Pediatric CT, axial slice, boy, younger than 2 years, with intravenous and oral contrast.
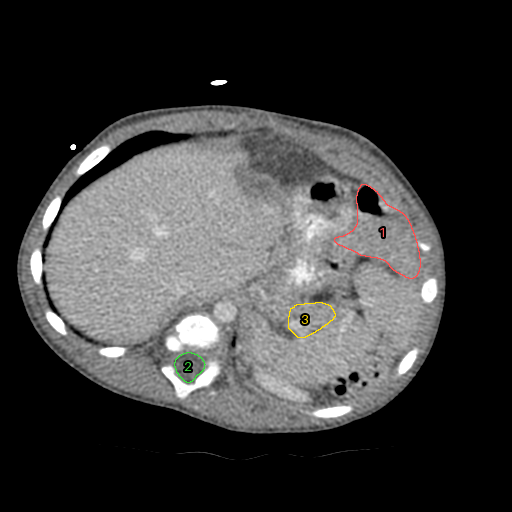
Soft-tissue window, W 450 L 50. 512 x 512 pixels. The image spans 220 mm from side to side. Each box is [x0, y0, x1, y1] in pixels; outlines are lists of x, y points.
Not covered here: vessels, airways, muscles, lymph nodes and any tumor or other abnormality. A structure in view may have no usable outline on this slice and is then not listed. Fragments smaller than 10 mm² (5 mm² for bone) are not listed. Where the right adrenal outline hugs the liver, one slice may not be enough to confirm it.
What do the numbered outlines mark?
1: small intestine
2: spinal canal
3: pancreas
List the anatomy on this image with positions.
[{"structure": "spinal canal", "location": ["outline 186,352 197,354 202,358 205,364 203,370 190,382 184,381 176,372 174,366 175,359 179,355"]},
{"structure": "right lung", "location": ["outline 152,131 166,132 169,134 182,135 184,137 176,141 151,147 133,155 89,183 64,203 67,192 74,183 105,158 110,152 125,141 140,134"]},
{"structure": "liver", "location": ["outline 197,144 222,146 245,154 245,158 231,168 233,176 246,195 277,203 284,226 282,238 268,248 263,266 251,278 235,285 198,289 179,297 167,306 156,328 141,341 118,343 89,334 62,312 46,280 46,260 65,210 88,187 150,150"]},
{"structure": "spleen", "location": ["outline 365,263 374,263 396,278 410,280 417,287 417,316 403,352 400,352 396,337 390,335 352,358 334,378 315,386 283,377 252,358 249,335 254,322 284,340 302,341 342,316 363,317 365,308 354,286 354,276"]},
{"structure": "stomach", "location": ["outline 314,174 331,175 351,186 356,217 349,230 335,235 325,245 326,279 319,291 282,307 274,297 272,273 284,255 289,238 286,201 301,181"]},
{"structure": "pancreas", "location": ["outline 315,302 322,302 330,305 335,313 335,316 327,324 315,332 305,337 297,337 288,328 288,316 290,308 296,304"]},
{"structure": "small intestine", "location": ["outline 361,184 373,188 388,205 402,212 408,219 415,235 420,258 419,271 415,277 405,277 393,270 384,260 360,255 334,241 335,237 351,231 357,223 356,195"]},
{"structure": "large intestine", "location": ["outline 329,244 347,250 357,256 357,260 351,270 351,279 353,286 353,292 351,294 336,293 329,291 324,287 328,279 325,251", "outline 390,337 393,337 397,346 398,359 393,370 380,386 366,396 354,400 336,398 328,393 328,384 337,378 353,360 379,347"]},
{"structure": "left kidney", "location": ["outline 256,371 262,372 282,382 305,390 311,394 313,397 313,401 292,401 275,395 262,387 254,379 252,374"]},
{"structure": "bones", "location": ["[30, 250, 42, 282]", "[42, 197, 60, 228]", "[46, 311, 65, 334]", "[77, 146, 109, 173]", "[100, 347, 124, 357]", "outline 211,362 214,362 218,368 218,372 211,381 207,385 202,385 191,390 183,397 180,397 177,394 174,384 162,371 162,368 170,366 173,369 173,373 177,378 184,384 192,385 195,383 196,379 208,368", "outline 192,315 206,316 215,325 217,328 216,340 210,343 208,346 201,347 197,345 183,343 177,350 169,349 166,344 168,338 176,338 179,334 176,330 176,326 183,319", "[313, 406, 350, 417]", "[398, 349, 417, 373]", "[421, 278, 436, 302]"]},
{"structure": "skin surface", "location": ["outline 192,106 254,108 350,130 376,146 394,164 421,201 441,243 444,267 441,314 431,346 419,368 408,383 378,409 346,423 313,431 229,429 100,385 65,361 37,331 22,298 18,255 30,221 53,182 78,153 115,122 149,110"]}]